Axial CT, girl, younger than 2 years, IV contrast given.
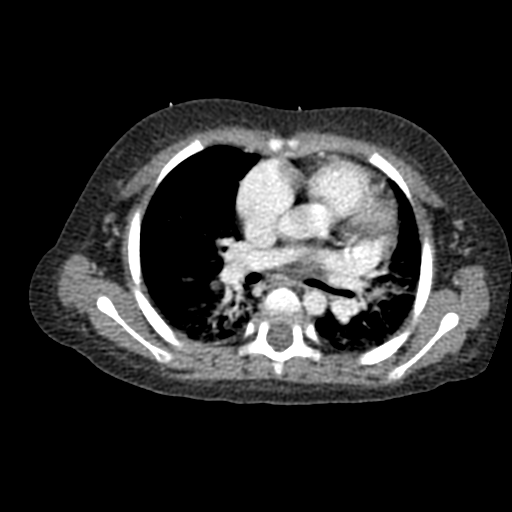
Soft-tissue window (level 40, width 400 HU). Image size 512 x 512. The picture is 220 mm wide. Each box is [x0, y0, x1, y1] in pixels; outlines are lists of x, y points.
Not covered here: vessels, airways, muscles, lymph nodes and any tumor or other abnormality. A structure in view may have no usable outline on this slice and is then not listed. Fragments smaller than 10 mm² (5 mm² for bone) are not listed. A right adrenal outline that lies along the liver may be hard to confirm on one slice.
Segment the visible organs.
Right lung: outline 213,145 229,145 255,153 258,160 237,188 238,236 215,240 222,262 214,284 216,308 229,316 242,314 246,320 229,337 206,340 192,338 173,326 154,304 142,273 140,231 149,201 163,179 181,162. Heart at outline 286,158 344,160 375,173 386,183 395,199 397,223 393,247 385,261 361,273 337,274 281,263 246,239 236,212 242,179 263,160. Esophagus at [263, 272, 297, 287]. Vertebral canal: outline 280,323 288,324 291,327 292,340 291,343 284,349 276,350 270,346 267,340 267,333 271,326. Left lung at outline 396,192 409,202 419,234 420,265 413,302 401,325 381,343 336,347 318,332 316,320 330,312 340,323 345,324 382,295 384,290 377,283 377,278 384,271 396,240. The bone is at outline 102,296 105,296 111,302 117,314 131,329 151,345 166,352 170,356 170,358 164,362 157,361 152,357 152,352 146,346 135,338 111,316 100,310 98,308 97,301; outline 137,213 139,215 138,283 134,281 128,260 129,233 132,220; outline 136,290 138,290 141,293 154,311 169,328 174,338 179,343 179,345 176,345 165,339 157,332 149,322 138,304 135,295; outline 196,140 202,146 201,149 185,157 171,168 158,181 160,173 165,165 174,156; outline 263,322 266,322 268,326 265,339 275,352 282,352 293,343 293,325 297,323 301,330 301,336 304,345 311,349 315,354 317,353 319,356 317,358 313,356 292,356 285,359 281,363 281,368 278,373 274,366 274,364 278,362 276,360 263,353 254,353 249,352 247,350 248,346 256,340 258,336 259,327; outline 279,288 286,288 296,296 300,303 298,311 294,311 290,315 284,312 270,314 265,306 266,298 272,291 277,290; [269, 139, 282, 151]; [288, 140, 298, 148]; outline 406,332 408,333 405,339 396,350 388,357 378,362 370,364 361,362 361,359 368,352; outline 375,153 391,165 401,176 407,187 409,196 395,180 381,168 370,161 370,158; outline 450,312 457,315 457,323 452,328 442,334 421,356 407,367 401,375 391,377 391,373 396,368 408,362 429,342 439,329 440,323 444,316; outline 426,243 429,246 431,254 431,283 424,306 421,311 415,316 414,310 420,280 422,255 424,245. Body surface (skin) at outline 204,98 236,99 280,108 374,108 401,116 434,137 510,236 511,272 507,299 510,303 484,366 465,379 382,401 242,404 176,397 143,389 104,372 49,336 36,321 30,306 32,276 95,168 114,143 146,116 179,102.